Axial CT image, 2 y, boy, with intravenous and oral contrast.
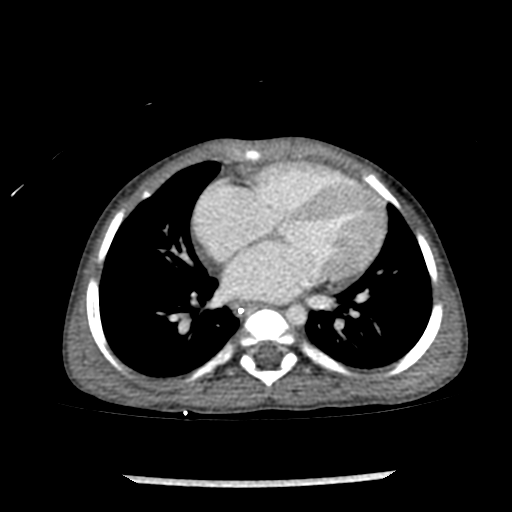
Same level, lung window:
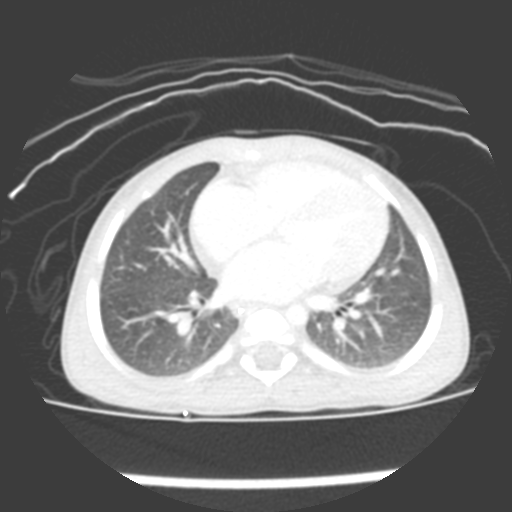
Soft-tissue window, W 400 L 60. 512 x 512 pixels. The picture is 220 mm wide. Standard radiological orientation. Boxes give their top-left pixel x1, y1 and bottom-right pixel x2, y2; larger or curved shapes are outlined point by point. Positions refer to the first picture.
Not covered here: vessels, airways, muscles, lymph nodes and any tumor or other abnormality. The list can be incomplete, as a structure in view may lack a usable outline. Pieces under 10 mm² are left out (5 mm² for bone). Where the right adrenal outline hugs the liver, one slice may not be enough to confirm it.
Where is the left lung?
Outline [389, 206, 398, 211, 417, 241, 429, 275, 431, 311, 419, 338, 399, 358, 379, 367, 355, 367, 335, 359, 314, 344, 306, 333, 306, 322, 312, 311, 332, 312, 339, 305, 336, 296, 357, 281, 375, 260, 388, 233] with a hole [365, 288, 369, 289, 370, 297, 361, 304, 355, 303, 354, 296] with a hole [336, 317, 343, 317, 346, 321, 343, 338, 332, 326].
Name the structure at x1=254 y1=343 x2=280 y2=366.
Spinal canal.
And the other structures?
Right lung: outline [209, 160, 219, 164, 219, 171, 195, 201, 189, 219, 189, 236, 197, 258, 207, 274, 217, 281, 217, 286, 203, 304, 197, 293, 192, 291, 189, 294, 190, 307, 169, 313, 166, 317, 175, 322, 177, 332, 184, 335, 190, 329, 193, 311, 201, 313, 225, 306, 239, 325, 215, 354, 186, 373, 165, 377, 146, 375, 124, 363, 104, 334, 100, 317, 100, 280, 106, 255, 122, 223, 143, 200, 180, 170] with a hole [182, 244, 194, 264, 192, 266, 169, 250, 174, 245, 180, 252]
Heart: outline [284, 161, 318, 162, 368, 185, 383, 202, 387, 212, 387, 230, 378, 253, 355, 280, 338, 289, 320, 291, 278, 306, 242, 299, 227, 290, 202, 259, 194, 241, 191, 222, 195, 204, 218, 176, 229, 170]
Esophagus: x1=234 y1=303 x2=261 y2=317
Bones: outline [91, 281, 93, 281, 97, 287, 98, 315, 104, 338, 104, 347, 117, 366, 113, 364, 102, 352, 95, 341, 89, 326, 86, 297, 88, 286]; outline [120, 212, 123, 214, 121, 220, 113, 234, 105, 254, 100, 259, 100, 248, 105, 235, 113, 219]; outline [227, 346, 230, 347, 231, 352, 225, 360, 216, 363, 208, 371, 193, 378, 193, 376, 200, 369, 214, 360]; outline [289, 353, 292, 353, 295, 356, 295, 362, 286, 372, 269, 385, 267, 385, 260, 378, 250, 373, 241, 364, 242, 357, 246, 355, 251, 358, 254, 363, 254, 369, 256, 371, 278, 371, 282, 368, 282, 360]; x1=242 y1=309 x2=293 y2=345; x1=248 y1=151 x2=259 y2=159; outline [304, 346, 307, 346, 310, 349, 326, 356, 345, 371, 343, 372, 331, 369, 313, 359, 304, 350]; outline [370, 175, 374, 176, 389, 192, 397, 202, 398, 206, 382, 196, 365, 180, 365, 178]; outline [438, 305, 441, 307, 441, 319, 438, 330, 429, 346, 411, 365, 397, 373, 391, 373, 419, 341, 428, 325, 434, 307]; x1=418 y1=235 x2=436 y2=280
Skin surface: outline [282, 136, 320, 140, 366, 158, 390, 174, 421, 207, 441, 243, 465, 314, 467, 351, 457, 374, 440, 389, 397, 405, 317, 411, 271, 410, 235, 415, 204, 415, 186, 409, 162, 413, 122, 407, 97, 399, 76, 386, 66, 370, 62, 353, 66, 310, 86, 245, 114, 197, 151, 166, 199, 144, 224, 138]